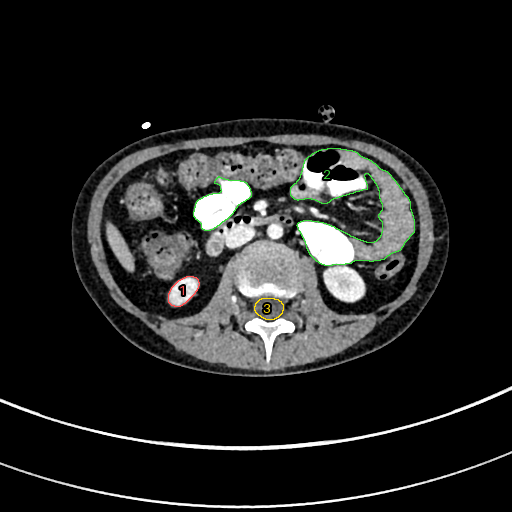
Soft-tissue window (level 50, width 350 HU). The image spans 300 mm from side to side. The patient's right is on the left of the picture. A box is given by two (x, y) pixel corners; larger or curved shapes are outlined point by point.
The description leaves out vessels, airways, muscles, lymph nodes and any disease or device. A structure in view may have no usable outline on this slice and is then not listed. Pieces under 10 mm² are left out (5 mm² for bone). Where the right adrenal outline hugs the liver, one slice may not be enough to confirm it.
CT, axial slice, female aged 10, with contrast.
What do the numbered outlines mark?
1: right kidney
2: small bowel
3: vertebral canal
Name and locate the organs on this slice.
Liver: outline (106, 221) (109, 221) (114, 224) (124, 238) (133, 258) (133, 272) (126, 270) (120, 264) (114, 254) (105, 234); area 2.6 cm². Large bowel: (125, 182)-(163, 221); (141, 230)-(193, 279); (156, 168)-(171, 186); outline (285, 148) (296, 150) (302, 155) (298, 175) (292, 181) (267, 189) (258, 188) (243, 179) (217, 175) (207, 186) (187, 190) (178, 179) (179, 164) (194, 153) (212, 156) (224, 151) (245, 156) (258, 157) (267, 154) (275, 157); outline (398, 253) (402, 254) (405, 259) (401, 269) (388, 279) (378, 279) (374, 274) (375, 269) (381, 263) (387, 261) (393, 254); area 25.8 cm². Right kidney: (168, 276)-(199, 306); area 2.3 cm². Small bowel: outline (218, 176) (229, 180) (240, 180) (246, 182) (250, 188) (251, 196) (239, 204) (233, 213) (219, 225) (213, 229) (204, 230) (201, 228) (201, 224) (193, 216) (195, 203) (203, 196) (218, 193) (221, 190) (220, 186) (214, 183); outline (327, 148) (352, 150) (371, 160) (387, 171) (408, 197) (414, 232) (400, 250) (380, 260) (355, 260) (332, 265) (321, 264) (309, 254) (296, 225) (303, 220) (329, 224) (367, 242) (375, 241) (382, 231) (378, 217) (382, 209) (379, 191) (367, 173) (364, 175) (367, 189) (327, 203) (310, 198) (297, 200) (290, 195) (290, 187) (299, 178) (304, 160) (312, 153); area 34.2 cm². The duodenum is at outline (242, 213) (258, 218) (267, 218) (276, 214) (287, 214) (291, 217) (293, 224) (291, 226) (287, 226) (276, 221) (272, 221) (267, 224) (261, 225) (235, 225) (224, 237) (221, 252) (216, 256) (208, 255) (205, 247) (210, 235) (229, 219); area 3.8 cm². Vertebral canal at (254, 298)-(283, 319). Left kidney: (323, 265)-(365, 302); area 4.2 cm². Bone: outline (244, 279) (245, 283) (251, 288) (258, 288) (264, 284) (272, 284) (278, 289) (284, 290) (286, 292) (282, 295) (278, 295) (272, 292) (263, 292) (257, 295) (246, 295) (240, 290) (240, 286) (244, 282); outline (254, 318) (259, 318) (265, 322) (273, 322) (277, 319) (282, 318) (290, 321) (294, 325) (294, 329) (292, 332) (282, 332) (274, 338) (269, 360) (267, 360) (266, 358) (265, 345) (262, 337) (258, 333) (248, 331) (245, 328) (246, 323). Body surface (skin): outline (240, 118) (295, 118) (341, 125) (372, 134) (406, 152) (435, 183) (449, 224) (445, 266) (421, 312) (386, 345) (344, 363) (305, 373) (272, 377) (208, 373) (175, 365) (143, 351) (116, 330) (88, 294) (76, 270) (70, 237) (74, 207) (88, 177) (114, 153) (149, 136).